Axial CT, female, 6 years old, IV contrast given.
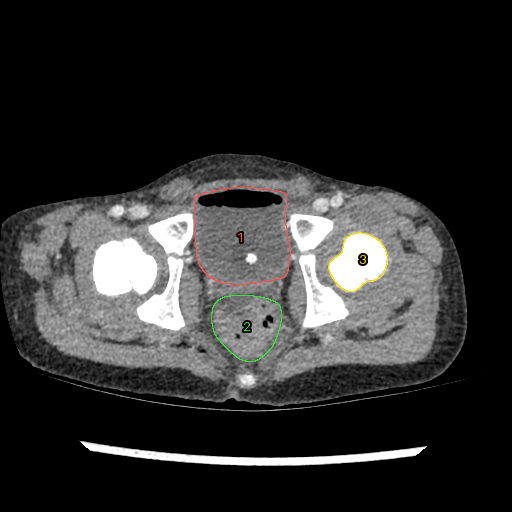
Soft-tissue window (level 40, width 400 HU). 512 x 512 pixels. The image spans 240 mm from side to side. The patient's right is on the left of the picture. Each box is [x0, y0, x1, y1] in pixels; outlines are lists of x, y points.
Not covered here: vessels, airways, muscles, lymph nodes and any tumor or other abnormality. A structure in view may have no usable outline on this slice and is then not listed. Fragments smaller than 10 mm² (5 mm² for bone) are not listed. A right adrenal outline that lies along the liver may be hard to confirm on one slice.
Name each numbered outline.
1: bladder
2: rectum
3: upper left femur
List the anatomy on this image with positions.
[{"structure": "bladder", "location": ["outline 232,187 264,188 286,194 285,224 290,255 284,277 230,284 211,278 200,267 195,245 194,198 205,192"]},
{"structure": "rectum", "location": ["outline 230,295 260,296 273,300 280,306 281,321 276,339 272,347 255,361 239,359 214,334 211,323 212,307 218,299"]},
{"structure": "upper right femur", "location": ["outline 127,237 135,239 143,250 153,257 156,264 155,279 151,287 142,294 138,294 132,288 125,293 105,295 97,290 94,283 93,263 96,250 105,242"]},
{"structure": "upper left femur", "location": ["[328, 232, 387, 291]"]},
{"structure": "remaining bones", "location": ["outline 170,256 180,259 183,262 178,286 178,305 184,324 176,330 146,322 140,319 137,313 137,308 139,306 153,295 160,295 165,290 169,279 167,259", "[148, 213, 192, 255]", "[289, 214, 333, 251]", "outline 308,254 313,254 315,256 315,276 318,282 323,286 331,288 341,298 344,307 348,311 347,315 342,319 317,326 304,326 307,295 299,259 302,255"]},
{"structure": "body surface (skin)", "location": ["outline 226,153 276,158 333,178 388,188 431,210 443,223 455,245 466,297 465,335 449,366 436,377 415,385 272,407 131,393 55,377 32,365 18,347 1,302 1,221 41,204 132,190 193,160"]}]